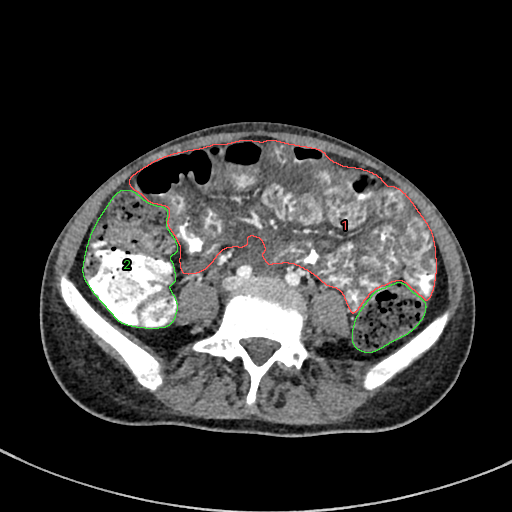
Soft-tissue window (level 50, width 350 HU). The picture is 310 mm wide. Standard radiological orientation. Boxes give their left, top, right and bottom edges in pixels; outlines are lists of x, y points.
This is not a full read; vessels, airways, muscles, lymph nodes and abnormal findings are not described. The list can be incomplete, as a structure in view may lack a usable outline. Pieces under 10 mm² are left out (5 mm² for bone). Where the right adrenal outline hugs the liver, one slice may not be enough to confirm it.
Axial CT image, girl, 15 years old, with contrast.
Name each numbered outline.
1: small intestine
2: large intestine
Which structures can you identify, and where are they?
Small intestine: outline (239, 140) (276, 140) (316, 148) (334, 162) (372, 172) (388, 186) (405, 193) (433, 236) (436, 273) (430, 297) (425, 300) (405, 282) (396, 280) (376, 288) (352, 313) (338, 289) (326, 285) (306, 269) (287, 262) (268, 264) (262, 256) (265, 249) (262, 241) (252, 235) (242, 247) (223, 249) (205, 269) (183, 273) (179, 262) (180, 246) (167, 223) (169, 209) (148, 201) (130, 186) (129, 179) (164, 156); 115.0 cm²
Large intestine: outline (120, 190) (131, 190) (147, 202) (167, 210) (166, 226) (177, 244) (177, 251) (170, 257) (175, 281) (169, 287) (177, 310) (173, 321) (165, 327) (145, 328) (121, 323) (93, 293) (83, 276) (90, 234) (112, 197); outline (396, 282) (405, 284) (425, 302) (426, 307) (422, 319) (407, 334) (375, 351) (364, 352) (357, 349) (352, 342) (352, 329) (356, 316) (375, 291); 49.5 cm²
Bones: outline (62, 278) (71, 283) (100, 317) (148, 353) (157, 362) (157, 374) (161, 382) (154, 389) (143, 385) (121, 354) (89, 327) (66, 303) (61, 290); outline (240, 295) (249, 295) (277, 304) (283, 310) (295, 310) (302, 318) (299, 342) (307, 354) (298, 368) (294, 364) (287, 366) (275, 360) (260, 378) (255, 399) (251, 403) (247, 402) (251, 376) (240, 356) (228, 360) (222, 355) (213, 355) (194, 348) (195, 344) (217, 332) (226, 307) (233, 298) with a hole (252, 336) (267, 337) (281, 344) (261, 366) (252, 362) (238, 342) (241, 338); outline (445, 315) (445, 323) (431, 345) (413, 357) (406, 365) (398, 369) (379, 385) (372, 388) (368, 388) (365, 385) (367, 375) (379, 363) (401, 349) (433, 322)
Skin surface: outline (236, 122) (290, 124) (347, 142) (411, 182) (452, 230) (465, 256) (473, 283) (473, 338) (454, 384) (434, 406) (415, 420) (386, 431) (306, 437) (217, 432) (175, 425) (127, 425) (107, 421) (86, 411) (65, 393) (55, 379) (42, 346) (39, 307) (44, 268) (63, 228) (105, 181) (128, 164) (191, 132)